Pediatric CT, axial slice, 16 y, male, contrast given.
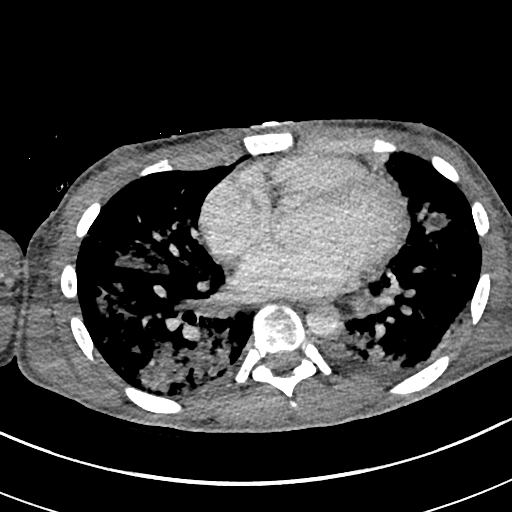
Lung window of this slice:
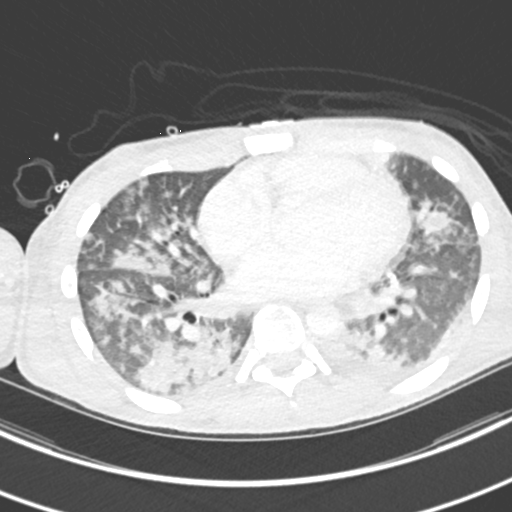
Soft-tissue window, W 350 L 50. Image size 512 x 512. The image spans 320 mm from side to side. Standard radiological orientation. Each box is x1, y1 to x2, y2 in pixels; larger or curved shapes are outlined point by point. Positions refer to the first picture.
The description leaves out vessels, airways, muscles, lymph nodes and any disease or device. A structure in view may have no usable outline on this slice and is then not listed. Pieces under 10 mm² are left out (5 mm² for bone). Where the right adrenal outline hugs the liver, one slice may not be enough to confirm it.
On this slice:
| Structure | Location |
|---|---|
| Spinal canal | x1=272 y1=351 x2=295 y2=373 |
| Right lung | outline [221, 166, 229, 166, 231, 170, 204, 197, 197, 221, 189, 227, 189, 234, 220, 267, 223, 281, 206, 297, 182, 298, 173, 306, 174, 314, 163, 320, 165, 327, 169, 332, 179, 329, 188, 344, 175, 347, 168, 338, 154, 339, 151, 354, 135, 375, 139, 383, 133, 385, 104, 358, 84, 322, 76, 271, 82, 241, 88, 237, 88, 231, 101, 209, 131, 182, 157, 172, 191, 172] with a hole [153, 230, 163, 235, 169, 230, 170, 234, 158, 242, 151, 236] with a hole [171, 242, 180, 251, 178, 258, 167, 248] with a hole [130, 250, 152, 264, 162, 256, 169, 272, 148, 274, 113, 264, 118, 252] with a hole [208, 277, 210, 289, 199, 292, 195, 284] with a hole [115, 282, 124, 289, 118, 294, 120, 304, 130, 314, 127, 317, 112, 313, 107, 318, 95, 306, 95, 297, 102, 289, 114, 291] with a hole [155, 283, 167, 291, 165, 298, 154, 293, 152, 286] with a hole [147, 314, 153, 317, 144, 328, 140, 319]; x1=182 y1=311 x2=195 y2=323; outline [239, 314, 251, 315, 251, 332, 245, 344, 237, 352, 239, 347, 238, 343, 231, 339, 229, 329, 226, 328, 222, 331, 217, 331, 209, 323, 211, 320, 212, 321, 215, 319, 225, 320, 228, 318, 234, 318] |
| Left lung | outline [399, 152, 425, 160, 463, 193, 471, 208, 481, 248, 479, 277, 473, 294, 427, 358, 412, 365, 404, 364, 402, 357, 385, 351, 380, 343, 386, 332, 383, 323, 376, 323, 372, 333, 352, 332, 347, 327, 351, 320, 377, 314, 391, 306, 397, 296, 411, 297, 415, 293, 412, 288, 400, 284, 390, 267, 390, 261, 406, 242, 411, 226, 407, 199, 387, 169, 390, 156] with a hole [422, 210, 441, 213, 446, 223, 440, 229, 428, 232, 417, 218] with a hole [403, 305, 411, 309, 409, 314, 401, 311]; x1=372 y1=278 x2=389 y2=293 |
| Heart | outline [274, 155, 347, 157, 381, 171, 392, 180, 405, 205, 409, 226, 403, 243, 374, 280, 339, 295, 298, 298, 254, 294, 226, 275, 200, 231, 202, 207, 210, 192, 239, 165] |
| Esophagus | outline [268, 297, 283, 297, 301, 300, 305, 303, 305, 305, 302, 308, 295, 308, 285, 303, 267, 303, 264, 301] |
| Bones | x1=61 y1=266 x2=76 y2=297; outline [72, 318, 77, 318, 83, 324, 91, 339, 91, 359, 83, 352, 74, 337, 71, 328]; outline [95, 203, 99, 205, 99, 211, 86, 232, 83, 235, 79, 236, 76, 233, 77, 225, 84, 212]; outline [128, 388, 133, 388, 153, 396, 171, 400, 175, 402, 180, 408, 176, 412, 171, 413, 158, 413, 146, 410, 135, 403, 128, 396, 126, 393, 126, 389]; x1=142 y1=160 x2=171 y2=174; outline [272, 305, 276, 307, 264, 318, 265, 320, 272, 322, 269, 325, 274, 328, 276, 325, 279, 326, 282, 324, 283, 326, 276, 331, 282, 334, 287, 333, 284, 338, 285, 341, 289, 344, 293, 344, 295, 342, 292, 338, 295, 335, 293, 331, 296, 329, 296, 325, 290, 315, 284, 310, 285, 308, 288, 308, 299, 318, 303, 328, 304, 337, 300, 343, 291, 350, 281, 349, 275, 352, 266, 351, 264, 355, 252, 365, 246, 378, 242, 382, 239, 382, 236, 377, 249, 351, 251, 349, 257, 349, 254, 335, 255, 317, 262, 309]; x1=244 y1=133 x2=291 y2=154; outline [308, 344, 311, 344, 317, 350, 329, 368, 329, 373, 327, 374, 322, 371, 313, 361, 311, 363, 314, 366, 315, 371, 311, 375, 301, 379, 294, 386, 290, 396, 288, 396, 283, 391, 268, 382, 254, 379, 252, 372, 261, 365, 267, 368, 274, 377, 291, 377, 294, 374, 294, 369, 299, 366, 304, 359, 310, 362, 312, 360, 305, 352, 305, 347]; x1=373 y1=140 x2=394 y2=151; outline [442, 357, 447, 357, 447, 365, 444, 370, 431, 383, 420, 390, 405, 394, 395, 393, 391, 391, 403, 381, 431, 365]; outline [434, 157, 441, 158, 447, 162, 455, 170, 458, 178, 454, 181, 442, 174, 434, 166, 432, 162]; x1=471 y1=274 x2=489 y2=323; x1=472 y1=202 x2=488 y2=234 |
| Skin surface | outline [320, 118, 381, 118, 424, 124, 453, 139, 480, 167, 511, 214, 509, 359, 425, 399, 382, 415, 332, 427, 281, 433, 192, 433, 130, 423, 43, 389, 13, 365, 1, 366, 1, 231, 20, 242, 29, 239, 57, 205, 66, 188, 95, 162, 121, 146, 208, 129, 267, 128] |